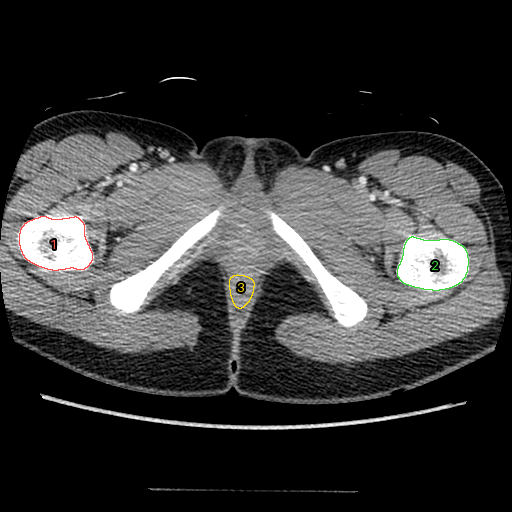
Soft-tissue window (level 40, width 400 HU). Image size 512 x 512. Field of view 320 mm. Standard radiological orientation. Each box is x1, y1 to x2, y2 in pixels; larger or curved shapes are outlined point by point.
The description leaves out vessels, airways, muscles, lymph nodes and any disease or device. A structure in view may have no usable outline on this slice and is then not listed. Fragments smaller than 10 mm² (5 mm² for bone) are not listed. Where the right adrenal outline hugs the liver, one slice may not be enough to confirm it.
Axial CT, female, 16 years old, IV and oral contrast given.
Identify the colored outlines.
1: right proximal femur
2: left proximal femur
3: rectum
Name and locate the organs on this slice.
| Structure | Location |
|---|---|
| Right proximal femur | outline [40, 216, 52, 219, 76, 216, 83, 222, 84, 235, 92, 252, 92, 260, 87, 267, 84, 269, 71, 267, 52, 270, 38, 266, 24, 257, 19, 245, 20, 229, 27, 221]; 12.9 cm² |
| Rectum | x1=229 y1=274 x2=254 y2=308; 2.7 cm² |
| Left proximal femur | outline [411, 236, 424, 240, 449, 239, 462, 245, 468, 257, 467, 272, 462, 281, 452, 287, 439, 290, 423, 289, 403, 283, 397, 276, 397, 268, 402, 258, 404, 244]; 12.3 cm² |
| Other bones | x1=55 y1=214 x2=60 y2=218; outline [215, 210, 219, 214, 213, 226, 161, 274, 136, 310, 126, 312, 112, 304, 110, 292, 115, 284, 144, 270, 159, 259, 193, 225]; outline [273, 213, 306, 243, 319, 262, 332, 276, 363, 300, 367, 309, 366, 314, 361, 320, 350, 326, 345, 326, 338, 321, 326, 294, 310, 267, 274, 229, 271, 217] |
| Skin surface | outline [77, 109, 104, 110, 161, 122, 198, 142, 223, 136, 276, 138, 303, 152, 350, 136, 404, 130, 432, 132, 458, 142, 496, 178, 510, 214, 510, 298, 494, 345, 479, 359, 417, 387, 364, 401, 322, 404, 266, 401, 236, 393, 202, 397, 145, 393, 98, 381, 32, 351, 15, 337, 1, 298, 1, 213, 16, 166, 33, 131, 47, 118] |